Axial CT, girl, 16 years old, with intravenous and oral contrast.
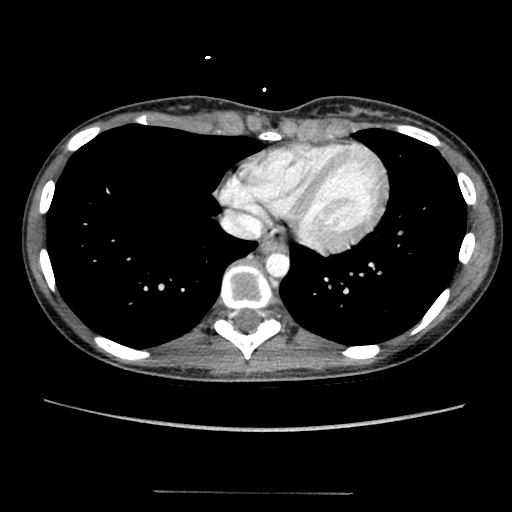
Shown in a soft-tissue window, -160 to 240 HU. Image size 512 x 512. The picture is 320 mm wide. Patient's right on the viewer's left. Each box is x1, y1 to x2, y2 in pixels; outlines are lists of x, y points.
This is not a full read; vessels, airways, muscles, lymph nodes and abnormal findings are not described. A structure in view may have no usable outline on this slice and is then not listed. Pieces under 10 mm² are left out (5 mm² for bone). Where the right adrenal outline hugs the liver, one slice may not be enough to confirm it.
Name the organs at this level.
Right lung, right breast, heart, spinal canal, esophagus, left lung and left breast.
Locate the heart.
Outline [332, 139, 352, 141, 369, 149, 380, 160, 387, 178, 387, 200, 380, 218, 350, 247, 335, 252, 318, 251, 280, 235, 239, 225, 220, 206, 217, 195, 222, 181, 250, 156, 282, 143].
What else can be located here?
Right lung: outline [129, 124, 169, 128, 200, 136, 244, 136, 262, 144, 258, 151, 242, 157, 225, 170, 209, 193, 217, 203, 218, 211, 207, 216, 226, 234, 254, 242, 255, 246, 226, 265, 215, 300, 190, 329, 147, 347, 119, 343, 87, 325, 62, 296, 48, 252, 48, 211, 68, 161, 97, 136] with a hole [161, 281, 166, 287, 159, 292, 156, 285]
Right breast: outline [182, 96, 201, 96, 213, 98, 220, 102, 221, 106, 212, 111, 193, 114, 178, 114, 155, 111, 147, 109, 145, 106, 154, 100]
Spinal canal: outline [243, 309, 253, 309, 258, 313, 260, 319, 259, 324, 255, 328, 250, 330, 244, 330, 237, 326, 235, 322, 236, 315, 240, 310]
Esophagus: x1=259 y1=240 x2=278 y2=253
Left lung: outline [361, 130, 388, 130, 434, 148, 457, 181, 465, 203, 465, 230, 451, 276, 425, 312, 410, 327, 388, 339, 351, 345, 315, 333, 300, 324, 284, 303, 280, 285, 290, 271, 290, 251, 294, 246, 329, 258, 349, 251, 376, 232, 388, 207, 390, 176, 379, 155, 354, 136] with a hole [369, 261, 377, 263, 376, 267, 383, 272, 380, 276, 366, 266] with a hole [325, 275, 332, 284, 330, 290, 322, 279] with a hole [341, 280, 350, 289, 346, 296, 341, 292]
Left breast: outline [328, 96, 365, 98, 403, 108, 441, 125, 452, 134, 454, 140, 449, 143, 424, 128, 405, 123, 359, 120, 345, 117, 304, 117, 296, 112, 304, 104, 314, 99]
Bones: outline [49, 181, 51, 181, 54, 186, 53, 194, 48, 208, 44, 212, 41, 212, 39, 209, 41, 193, 44, 186]; outline [42, 250, 45, 250, 47, 253, 51, 270, 53, 273, 53, 289, 48, 285, 41, 268, 39, 256]; outline [93, 127, 99, 129, 91, 139, 74, 150, 68, 148, 70, 140, 76, 134]; outline [98, 337, 105, 338, 133, 350, 146, 352, 148, 355, 143, 358, 132, 360, 120, 358, 101, 347, 95, 340]; x1=138 y1=116 x2=146 y2=123; outline [271, 319, 278, 322, 280, 328, 277, 332, 255, 347, 247, 359, 237, 346, 221, 335, 214, 327, 214, 324, 218, 320, 224, 320, 229, 323, 232, 326, 232, 328, 238, 333, 243, 335, 249, 335, 255, 333, 260, 324]; outline [238, 266, 252, 267, 256, 269, 265, 279, 271, 294, 264, 305, 257, 308, 234, 308, 228, 306, 224, 302, 221, 294, 224, 278, 232, 268] with a hole [241, 271, 248, 271, 258, 276, 258, 286, 262, 296, 259, 301, 249, 301, 245, 299, 235, 301, 231, 297, 232, 292, 230, 277, 234, 273]; x1=260 y1=132 x2=280 y2=140; outline [370, 345, 377, 346, 378, 351, 369, 358, 351, 358, 343, 353, 348, 348, 354, 346]; outline [400, 126, 411, 126, 423, 130, 433, 135, 439, 143, 437, 145, 433, 145, 411, 135, 403, 133, 398, 129]; outline [445, 290, 449, 291, 449, 295, 443, 307, 427, 325, 415, 333, 412, 333, 422, 322, 425, 314, 434, 302]; outline [460, 173, 466, 175, 473, 184, 476, 196, 475, 201, 473, 203, 468, 203, 464, 198, 458, 181, 458, 175]; outline [469, 233, 471, 233, 474, 237, 474, 247, 469, 259, 464, 263, 460, 260, 459, 253, 462, 242, 465, 236]
Skin surface: outline [186, 95, 222, 98, 272, 110, 292, 108, 326, 96, 358, 96, 396, 104, 440, 123, 472, 150, 497, 194, 503, 240, 499, 262, 489, 285, 459, 323, 427, 351, 397, 367, 365, 375, 282, 383, 206, 383, 141, 375, 112, 367, 87, 355, 51, 322, 28, 281, 21, 242, 28, 194, 54, 148, 85, 121, 128, 104]